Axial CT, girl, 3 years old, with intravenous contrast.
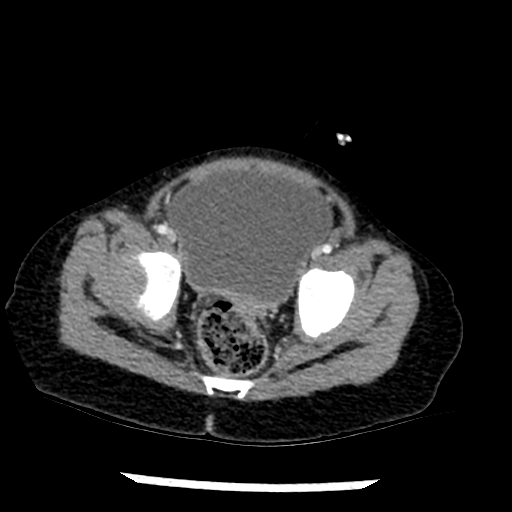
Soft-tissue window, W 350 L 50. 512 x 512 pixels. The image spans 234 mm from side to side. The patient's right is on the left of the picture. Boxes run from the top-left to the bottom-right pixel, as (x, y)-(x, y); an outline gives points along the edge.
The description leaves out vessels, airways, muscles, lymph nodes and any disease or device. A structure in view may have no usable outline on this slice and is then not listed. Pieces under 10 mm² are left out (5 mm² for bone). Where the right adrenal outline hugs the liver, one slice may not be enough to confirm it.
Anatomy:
Urinary bladder: outline (238, 165) (268, 168) (298, 178) (318, 190) (331, 211) (326, 237) (312, 249) (288, 296) (278, 303) (263, 303) (192, 287) (186, 278) (177, 234) (166, 217) (169, 200) (189, 181) (218, 168). Rectum: outline (216, 299) (226, 299) (240, 306) (266, 337) (267, 357) (262, 366) (249, 375) (242, 377) (219, 375) (213, 372) (202, 358) (196, 339) (195, 324) (202, 309). Bones: (138, 252)-(179, 319); outline (204, 377) (241, 380) (250, 382) (252, 384) (242, 397) (238, 397) (238, 394) (240, 392) (239, 389) (224, 390) (217, 387) (212, 387) (212, 392) (209, 393) (203, 379); outline (312, 270) (349, 274) (354, 288) (349, 307) (341, 321) (315, 337) (307, 334) (302, 328) (298, 306) (300, 281). Skin surface: outline (244, 145) (286, 150) (320, 165) (351, 189) (389, 229) (427, 258) (447, 280) (461, 319) (461, 342) (433, 399) (420, 412) (310, 443) (238, 445) (205, 437) (177, 437) (150, 431) (54, 398) (33, 379) (14, 337) (7, 305) (18, 270) (43, 233) (68, 214) (164, 166) (202, 152).